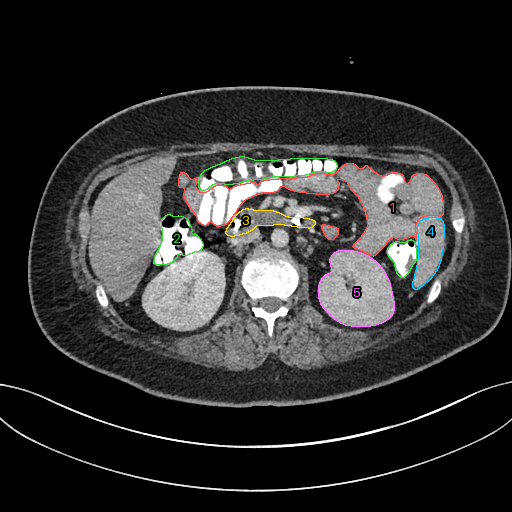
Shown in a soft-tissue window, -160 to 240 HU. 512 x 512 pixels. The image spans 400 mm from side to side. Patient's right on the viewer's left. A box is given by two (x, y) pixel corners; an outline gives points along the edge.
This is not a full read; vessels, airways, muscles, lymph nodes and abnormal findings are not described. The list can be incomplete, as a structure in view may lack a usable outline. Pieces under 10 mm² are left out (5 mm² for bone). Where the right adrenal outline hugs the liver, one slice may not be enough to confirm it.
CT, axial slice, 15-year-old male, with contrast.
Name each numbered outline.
1: small bowel
2: large bowel
3: duodenum
4: spleen
5: left kidney
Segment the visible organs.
| Label | Position |
|---|---|
| Vertebral canal | (262, 296)-(279, 312) |
| Liver | outline (154, 157) (175, 160) (169, 179) (160, 187) (159, 241) (134, 292) (117, 301) (90, 263) (92, 211) (99, 194) (113, 179) |
| Spleen | (412, 217)-(444, 289) |
| Duodenum | outline (245, 208) (254, 210) (273, 210) (289, 217) (309, 218) (314, 220) (315, 224) (309, 228) (283, 224) (257, 225) (252, 230) (246, 233) (234, 236) (227, 235) (225, 233) (226, 228) (235, 215) |
| Small bowel | outline (346, 163) (353, 163) (359, 168) (367, 165) (382, 176) (397, 172) (403, 175) (406, 183) (413, 174) (426, 174) (442, 195) (443, 214) (421, 217) (415, 225) (416, 239) (413, 236) (393, 237) (373, 256) (352, 246) (364, 232) (367, 219) (360, 200) (342, 179) (337, 180) (338, 189) (329, 194) (299, 192) (281, 186) (274, 192) (254, 195) (239, 206) (226, 224) (220, 226) (198, 222) (184, 198) (184, 189) (178, 185) (180, 172) (191, 179) (197, 177) (196, 188) (205, 192) (217, 184) (229, 189) (269, 179) (333, 174); (322, 224)-(338, 239) |
| Large bowel | (153, 214)-(203, 264); outline (239, 156) (255, 160) (327, 158) (334, 160) (337, 167) (332, 172) (315, 171) (305, 175) (273, 176) (264, 179) (249, 179) (233, 184) (215, 183) (205, 190) (201, 190) (198, 187) (198, 179) (204, 170); (387, 239)-(416, 277) |
| Right kidney | outline (198, 252) (210, 252) (223, 264) (225, 288) (218, 308) (205, 324) (195, 329) (178, 330) (158, 324) (142, 306) (145, 288) (168, 266) |
| Left kidney | outline (338, 250) (361, 252) (375, 260) (383, 269) (389, 280) (394, 301) (394, 310) (388, 319) (370, 326) (345, 325) (334, 319) (322, 307) (318, 298) (318, 285) (323, 276) (331, 271) (329, 259) |
| Bone | (98, 290)-(107, 305); (242, 261)-(297, 298); outline (281, 307) (284, 307) (287, 310) (287, 312) (284, 315) (278, 316) (274, 320) (272, 331) (271, 333) (269, 333) (267, 322) (262, 317) (256, 316) (253, 309) (261, 308) (268, 313) (272, 313) (277, 311); (428, 283)-(439, 300); (454, 220)-(462, 230) |
| Body surface (skin) | outline (232, 86) (319, 88) (380, 96) (426, 110) (461, 133) (486, 163) (510, 223) (510, 295) (499, 320) (487, 335) (452, 357) (389, 385) (342, 399) (292, 407) (213, 407) (157, 397) (103, 375) (53, 345) (38, 324) (32, 308) (28, 254) (42, 195) (61, 158) (87, 131) (121, 110) (170, 94) |